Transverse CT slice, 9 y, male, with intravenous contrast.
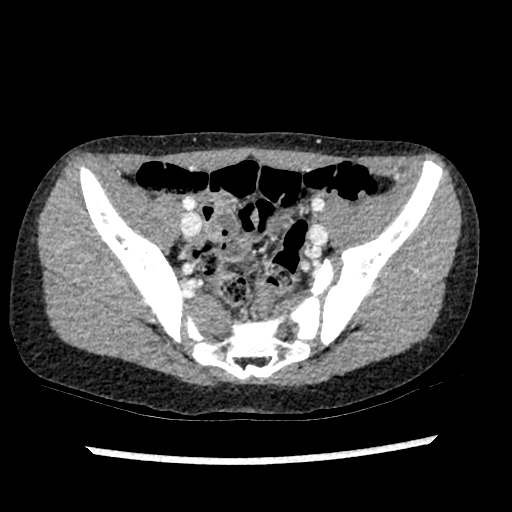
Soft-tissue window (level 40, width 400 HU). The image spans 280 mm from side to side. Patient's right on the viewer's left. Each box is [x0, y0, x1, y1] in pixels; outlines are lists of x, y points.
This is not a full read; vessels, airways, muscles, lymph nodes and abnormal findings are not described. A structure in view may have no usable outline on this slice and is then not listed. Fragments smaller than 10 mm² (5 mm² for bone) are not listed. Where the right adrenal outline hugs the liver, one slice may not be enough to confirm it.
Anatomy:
- Small intestine: outline 245,158 300,171 301,185 311,194 278,235 266,235 244,257 227,263 205,235 204,219 197,203 209,187 212,170
- Large intestine: outline 146,160 164,160 175,163 188,170 207,171 209,175 207,188 203,191 189,194 164,194 142,189 134,183 133,178 138,166; outline 299,215 309,220 309,229 297,275 286,291 265,305 245,305 237,308 224,305 211,293 206,280 190,261 190,248 211,242 223,265 231,272 245,274 253,285 266,269 270,254 280,244 285,228; outline 343,159 353,159 364,164 377,179 381,189 366,199 349,201 324,191 303,186 302,177 306,170
- Bones: outline 83,167 93,174 125,224 157,246 172,269 182,304 178,342 165,330 121,261 94,226 81,188 80,171; outline 326,259 329,260 333,275 328,285 316,296 319,301 319,325 315,335 311,339 300,340 309,347 305,358 286,364 267,377 250,374 243,379 219,366 201,364 196,360 192,354 194,346 199,342 188,335 188,317 202,337 200,341 206,344 220,344 228,340 234,335 234,325 276,319 281,320 272,335 274,338 288,344 298,340 299,324 292,319 291,314 314,294 311,291 315,280 314,272 with a hole 242,355 270,355 272,359 261,368 248,365 243,370 232,360 233,356; outline 426,161 439,166 442,174 425,213 380,268 372,282 372,289 364,296 344,327 325,344 320,338 323,306 329,290 340,278 344,264 342,253 376,239 392,224 416,188
- Skin surface: outline 190,132 300,132 354,140 402,141 425,146 451,162 465,181 475,205 479,224 479,263 469,312 449,348 425,372 393,391 354,405 299,415 226,413 193,416 168,413 89,395 47,381 34,373 25,363 14,338 9,316 9,289 19,229 37,186 62,155 82,143 116,135